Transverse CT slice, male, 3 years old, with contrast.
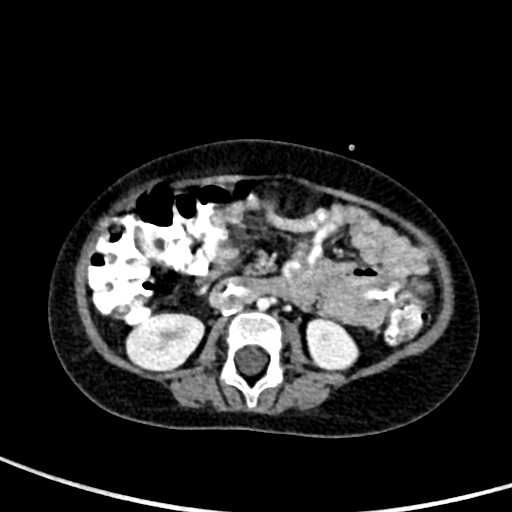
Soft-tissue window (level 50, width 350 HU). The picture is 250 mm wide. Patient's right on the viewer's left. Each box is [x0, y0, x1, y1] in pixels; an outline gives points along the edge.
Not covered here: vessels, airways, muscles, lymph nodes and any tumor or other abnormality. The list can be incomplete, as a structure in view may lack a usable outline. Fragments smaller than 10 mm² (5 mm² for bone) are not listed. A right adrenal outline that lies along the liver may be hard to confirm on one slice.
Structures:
- Large intestine: outline 157,183 165,184 174,192 173,210 193,240 194,256 186,270 179,303 176,306 163,305 135,325 130,325 99,313 94,306 88,282 88,259 110,218; [233, 178, 252, 199]; [260, 199, 276, 209]; [384, 290, 430, 346]
- Right kidney: outline 164,314 186,314 195,317 203,325 203,334 189,356 179,366 163,371 139,367 126,352 128,335 140,322 152,316
- Small intestine: outline 213,182 229,182 232,195 240,201 255,192 263,210 288,219 299,219 332,203 366,209 385,225 433,253 431,274 436,294 435,307 407,287 395,293 395,301 385,310 383,324 376,328 345,323 299,309 288,300 288,285 281,268 296,245 309,240 314,234 278,229 262,212 255,210 245,215 249,235 241,250 240,265 216,279 204,295 196,296 188,270 194,261 197,245 178,217 175,201 179,189 with a hole 346,222 349,224 350,241 370,264 368,267 360,267 355,262 333,262 323,255 322,239
- Duodenum: [209, 276, 286, 309]
- Left kidney: [306, 318, 358, 370]
- Bones: outline 255,312 271,317 279,326 278,366 281,370 281,380 274,386 263,388 255,398 255,404 250,407 246,401 247,395 237,386 227,383 222,377 222,372 228,359 230,349 228,338 232,322 241,314 with a hole 247,343 256,343 264,347 270,355 267,372 251,387 235,372 233,362 234,352
- Skin surface: outline 230,139 278,140 353,156 410,189 448,228 475,281 479,299 479,337 466,374 452,393 429,413 389,431 348,438 235,429 169,429 130,421 104,410 82,393 67,375 49,332 48,291 57,254 75,220 102,190 131,169 176,150